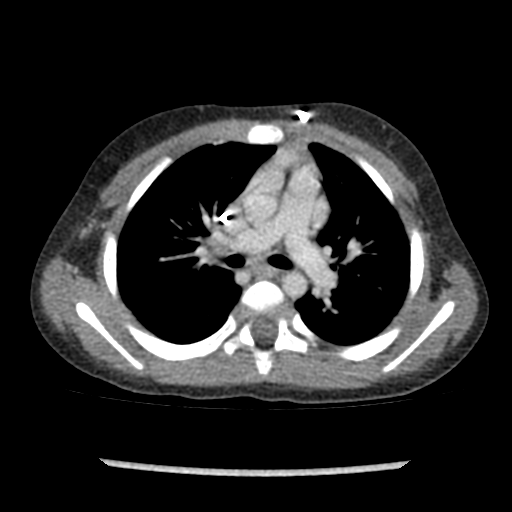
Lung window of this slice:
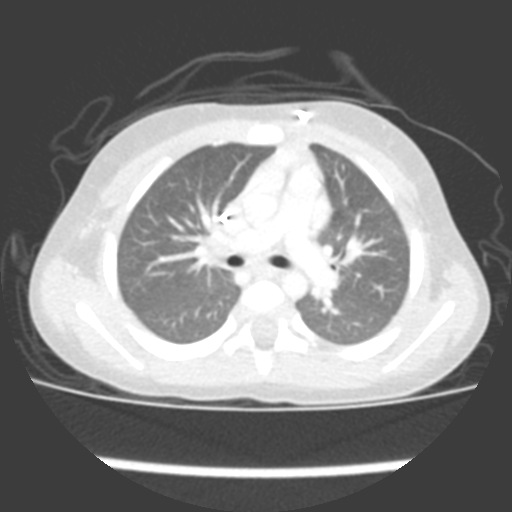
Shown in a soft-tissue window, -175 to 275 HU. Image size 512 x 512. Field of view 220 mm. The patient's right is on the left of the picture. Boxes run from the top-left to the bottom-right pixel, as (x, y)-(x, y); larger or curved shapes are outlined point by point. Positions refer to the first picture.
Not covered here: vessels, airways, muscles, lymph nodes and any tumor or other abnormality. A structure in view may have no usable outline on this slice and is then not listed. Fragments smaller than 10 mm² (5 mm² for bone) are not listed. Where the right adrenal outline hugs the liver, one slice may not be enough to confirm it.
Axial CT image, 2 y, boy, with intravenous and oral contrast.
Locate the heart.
Outline (283, 154) (305, 157) (315, 166) (327, 199) (327, 213) (322, 226) (313, 237) (301, 243) (283, 244) (260, 238) (248, 226) (239, 207) (239, 196) (247, 183) (270, 159); about 11.5 cm² on this slice.
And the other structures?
- Right lung: outline (230, 142) (271, 146) (273, 152) (255, 168) (243, 188) (220, 213) (217, 199) (211, 209) (197, 201) (203, 232) (171, 236) (182, 242) (195, 242) (197, 244) (191, 251) (160, 255) (156, 260) (171, 262) (195, 258) (190, 270) (199, 271) (203, 267) (208, 271) (215, 268) (227, 270) (239, 288) (239, 295) (225, 320) (213, 332) (195, 341) (176, 343) (149, 329) (125, 302) (118, 284) (120, 236) (136, 205) (176, 161) (202, 146) (221, 146); about 30.8 cm² on this slice
- Esophagus: (251, 264)-(275, 279)
- Spinal canal: (252, 315)-(277, 347)
- Left lung: outline (315, 144) (344, 156) (374, 184) (395, 212) (409, 248) (407, 289) (401, 304) (379, 331) (355, 343) (336, 343) (322, 337) (306, 324) (296, 307) (296, 303) (308, 294) (321, 302) (322, 313) (339, 314) (332, 295) (342, 279) (342, 268) (360, 256) (377, 254) (364, 250) (375, 241) (373, 239) (364, 243) (355, 234) (338, 252) (331, 244) (320, 242) (319, 237) (330, 221) (333, 208) (324, 186) (324, 174) (311, 149); about 22.1 cm² on this slice
- Skeleton: outline (79, 302) (83, 302) (87, 305) (112, 338) (142, 365) (140, 369) (135, 367) (94, 327) (78, 315) (76, 311) (76, 304); (103, 236)-(115, 295); outline (166, 158) (170, 160) (168, 163) (159, 172) (137, 200) (128, 208) (128, 203) (134, 190) (145, 177); outline (230, 316) (235, 322) (235, 328) (213, 351) (203, 356) (197, 356) (184, 360) (167, 360) (157, 356) (140, 344) (130, 332) (128, 327) (129, 325) (164, 342) (176, 345) (189, 345) (200, 342) (216, 333) (226, 323); (224, 325)-(253, 354); (242, 281)-(282, 310); (248, 125)-(282, 143); (254, 351)-(271, 374); outline (281, 319) (285, 320) (286, 327) (292, 335) (304, 341) (307, 344) (306, 350) (304, 352) (289, 349) (277, 350) (275, 348) (275, 342) (278, 336) (279, 321); (292, 314)-(312, 338); outline (396, 328) (398, 332) (393, 340) (382, 350) (372, 356) (362, 360) (353, 360) (343, 357) (340, 354) (348, 348) (367, 342); outline (361, 159) (369, 164) (382, 177) (391, 190) (392, 200) (382, 191) (364, 169) (359, 161); outline (449, 301) (453, 302) (453, 309) (445, 320) (423, 339) (398, 364) (392, 369) (384, 371) (383, 369) (390, 362) (402, 354) (422, 334) (437, 313); (411, 230)-(424, 294)
- Outer skin contour: outline (314, 102) (348, 104) (382, 118) (416, 147) (429, 166) (449, 215) (480, 273) (487, 295) (487, 318) (483, 330) (470, 351) (450, 371) (417, 391) (358, 403) (195, 400) (125, 391) (81, 371) (52, 348) (40, 332) (31, 307) (31, 282) (36, 262) (52, 228) (89, 167) (114, 138) (149, 116) (183, 106)